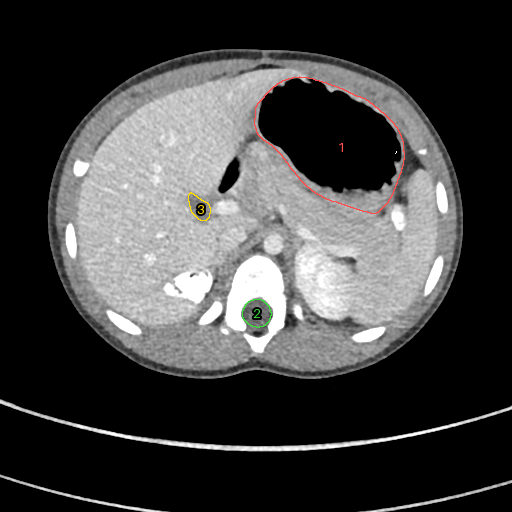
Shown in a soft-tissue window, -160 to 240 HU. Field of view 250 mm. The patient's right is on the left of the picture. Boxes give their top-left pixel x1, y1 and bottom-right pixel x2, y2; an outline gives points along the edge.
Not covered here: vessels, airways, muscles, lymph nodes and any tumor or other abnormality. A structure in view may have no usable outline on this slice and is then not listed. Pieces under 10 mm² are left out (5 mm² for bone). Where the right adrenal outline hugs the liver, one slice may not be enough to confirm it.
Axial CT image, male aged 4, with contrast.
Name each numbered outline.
1: stomach
2: spinal canal
3: gallbladder
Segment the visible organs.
Spinal canal: x1=242 y1=299 x2=271 y2=327
Liver: outline [274, 68, 293, 69, 303, 75, 284, 77, 263, 93, 253, 106, 250, 130, 223, 161, 209, 194, 203, 197, 190, 189, 186, 197, 190, 214, 199, 222, 221, 215, 241, 215, 256, 218, 257, 227, 249, 231, 238, 225, 221, 232, 218, 254, 211, 264, 186, 269, 163, 283, 160, 291, 165, 296, 181, 298, 197, 306, 192, 316, 168, 324, 147, 324, 125, 316, 89, 282, 76, 240, 80, 193, 98, 147, 123, 119, 149, 102, 209, 81]
Gallbladder: x1=188 y1=192 x2=210 y2=220
Spleen: outline [421, 169, 432, 180, 437, 207, 436, 246, 425, 282, 414, 301, 401, 312, 376, 323, 356, 322, 350, 315, 356, 290, 363, 279, 385, 266, 397, 253, 407, 220, 408, 182, 411, 175]
Stomach: outline [299, 76, 326, 82, 365, 98, 397, 127, 403, 141, 403, 165, 391, 197, 378, 212, 362, 211, 315, 193, 257, 134, 254, 125, 257, 103, 277, 83]
Pancreas: outline [257, 141, 271, 147, 296, 178, 318, 197, 366, 214, 388, 216, 398, 233, 398, 247, 392, 257, 371, 273, 359, 273, 355, 268, 357, 254, 348, 244, 323, 243, 292, 217, 282, 203, 271, 209, 264, 207, 258, 198, 256, 169, 246, 152, 249, 145]
Duodenum: x1=214 y1=152 x2=245 y2=197
Large intestine: x1=162 y1=269 x2=212 y2=303; x1=387 y1=202 x2=406 y2=230; x1=401 y1=176 x2=407 y2=195
Left kidney: outline [305, 240, 311, 240, 334, 258, 347, 263, 355, 272, 356, 287, 348, 315, 343, 319, 331, 320, 318, 315, 308, 305, 296, 286, 294, 256, 299, 245]
Skeleton: x1=65 y1=224 x2=76 y2=257; x1=74 y1=160 x2=89 y2=175; x1=107 y1=310 x2=140 y2=334; x1=199 y1=301 x2=221 y2=324; outline [256, 255, 268, 258, 278, 268, 283, 282, 282, 294, 285, 298, 283, 326, 270, 338, 261, 352, 252, 349, 244, 334, 259, 338, 269, 331, 268, 324, 273, 316, 273, 310, 262, 297, 253, 297, 243, 305, 241, 318, 245, 323, 245, 329, 235, 330, 227, 324, 225, 319, 228, 295, 234, 275, 241, 264]; x1=294 y1=306 x2=302 y2=318; x1=352 y1=327 x2=384 y2=342; x1=424 y1=256 x2=442 y2=294; x1=436 y1=183 x2=447 y2=212
Outer skin contour: outline [235, 48, 311, 52, 374, 70, 411, 96, 431, 122, 449, 155, 459, 186, 463, 219, 455, 273, 439, 306, 422, 328, 400, 348, 372, 365, 319, 379, 264, 371, 210, 379, 159, 373, 136, 363, 105, 341, 80, 315, 62, 285, 48, 236, 48, 197, 58, 158, 79, 122, 110, 91, 151, 66, 191, 53]